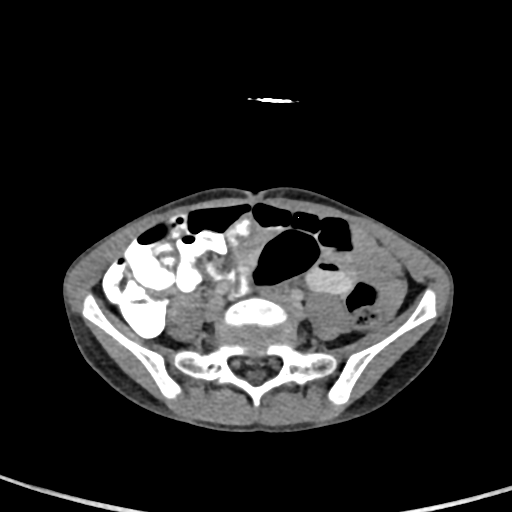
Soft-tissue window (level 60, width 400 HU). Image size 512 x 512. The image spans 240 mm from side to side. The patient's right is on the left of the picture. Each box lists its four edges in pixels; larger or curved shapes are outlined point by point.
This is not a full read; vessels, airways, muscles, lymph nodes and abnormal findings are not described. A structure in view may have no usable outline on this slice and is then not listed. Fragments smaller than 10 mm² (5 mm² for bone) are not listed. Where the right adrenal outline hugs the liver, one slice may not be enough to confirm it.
CT, axial slice, 7-year-old male, with contrast.
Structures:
| Organ or tissue | Where |
|---|---|
| Small intestine | outline (254, 201) (338, 216) (367, 231) (396, 259) (407, 281) (405, 295) (395, 316) (386, 320) (382, 292) (365, 278) (359, 277) (339, 294) (308, 289) (304, 277) (321, 259) (322, 245) (314, 233) (291, 226) (280, 229) (261, 244) (248, 272) (252, 292) (239, 299) (228, 299) (229, 285) (225, 280) (205, 280) (192, 292) (171, 296) (136, 280) (124, 251) (140, 232) (192, 208) |
| Large intestine | outline (119, 256) (126, 258) (127, 269) (139, 286) (160, 294) (169, 300) (163, 329) (155, 337) (146, 338) (139, 334) (127, 322) (120, 308) (112, 303) (104, 293) (104, 276) (110, 265); outline (288, 228) (298, 229) (315, 236) (321, 249) (319, 259) (307, 272) (281, 285) (268, 289) (256, 287) (250, 280) (250, 272) (261, 247) (278, 232); outline (358, 280) (365, 280) (373, 284) (380, 292) (381, 308) (385, 319) (383, 324) (379, 327) (368, 330) (360, 330) (352, 325) (348, 317) (344, 305) (344, 298) |
| Skeleton | outline (89, 295) (93, 298) (105, 318) (122, 335) (162, 357) (166, 373) (180, 389) (174, 397) (169, 398) (165, 396) (143, 363) (129, 349) (83, 314) (84, 302); outline (272, 345) (286, 345) (302, 355) (331, 356) (335, 361) (335, 368) (333, 371) (303, 383) (290, 380) (276, 385) (265, 391) (256, 405) (251, 395) (242, 387) (231, 382) (221, 382) (217, 377) (209, 380) (195, 377) (175, 364) (175, 357) (181, 352) (194, 352) (200, 356) (207, 356) (223, 346) (239, 346) (243, 348) (243, 352) (229, 355) (226, 358) (227, 366) (238, 379) (253, 387) (258, 387) (276, 377) (284, 364) (280, 355) (267, 352); outline (253, 298) (267, 300) (279, 306) (285, 314) (285, 319) (279, 323) (275, 323) (272, 325) (260, 325) (257, 323) (243, 323) (240, 325) (233, 325) (226, 322) (226, 313) (233, 305) (238, 302); outline (428, 290) (433, 292) (435, 296) (435, 315) (405, 331) (376, 353) (356, 379) (349, 393) (349, 397) (345, 402) (337, 404) (332, 401) (329, 397) (329, 392) (340, 377) (349, 358) (353, 354) (379, 343) (400, 328) (416, 310) (424, 294) |
| Outer skin contour | outline (278, 188) (313, 192) (367, 215) (423, 246) (445, 265) (453, 285) (451, 314) (441, 344) (427, 366) (388, 402) (365, 415) (293, 432) (229, 432) (199, 427) (144, 409) (112, 388) (86, 361) (70, 328) (64, 304) (64, 280) (72, 263) (111, 232) (182, 198) (215, 189) (262, 192) |